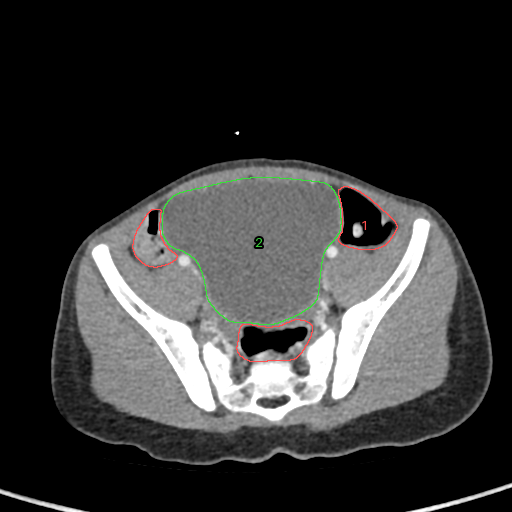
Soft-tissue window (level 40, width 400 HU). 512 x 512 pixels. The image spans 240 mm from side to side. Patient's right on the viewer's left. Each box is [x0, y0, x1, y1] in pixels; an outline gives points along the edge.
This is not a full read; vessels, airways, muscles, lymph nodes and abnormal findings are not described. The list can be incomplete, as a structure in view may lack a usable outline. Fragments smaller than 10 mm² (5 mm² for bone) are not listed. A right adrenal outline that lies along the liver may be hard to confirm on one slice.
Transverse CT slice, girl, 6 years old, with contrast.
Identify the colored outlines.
1: large bowel
2: bladder
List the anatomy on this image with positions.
[{"structure": "large bowel", "location": ["outline 151,209 161,210 159,223 160,235 167,247 177,255 176,259 172,262 157,267 148,266 142,263 135,256 132,248 136,230", "outline 294,319 305,320 312,325 311,336 302,352 296,358 290,360 249,361 237,352 238,332 242,324 271,327", "outline 343,186 354,188 369,197 395,221 397,228 385,245 375,249 357,249 343,245 338,241 337,239 342,231 342,209 338,189"], "area": "area 15.1 cm²"},
{"structure": "bladder", "location": ["outline 250,177 324,182 334,190 340,207 340,230 323,254 317,299 301,313 274,324 233,322 220,315 207,299 196,261 170,246 162,234 163,208 173,195"], "area": "area 43.4 cm²"},
{"structure": "bone", "location": ["outline 100,244 107,246 118,273 144,303 159,314 189,328 198,346 199,361 207,375 215,406 212,410 200,407 191,399 157,342 112,293 92,255 92,250", "outline 329,329 334,333 332,362 325,379 325,389 317,401 295,407 278,420 270,420 250,411 231,409 220,400 203,357 206,343 210,342 227,356 228,374 234,384 244,382 252,374 255,365 270,362 288,364 289,370 302,379 310,374 307,358 309,347 with a hole 280,395 287,395 290,399 276,408 264,408 256,402 260,397", "outline 419,218 426,220 429,227 418,266 409,283 376,326 353,385 342,397 334,398 332,385 342,318 352,306 371,297 391,277 409,245 413,224"]},
{"structure": "body surface (skin)", "location": ["outline 251,157 300,159 329,166 366,184 422,202 450,226 479,288 492,354 491,377 485,395 461,424 443,435 413,445 372,449 340,457 278,457 251,464 189,465 163,461 131,447 94,439 74,428 62,416 51,388 51,351 64,279 80,245 99,226 180,176 216,162"]}]